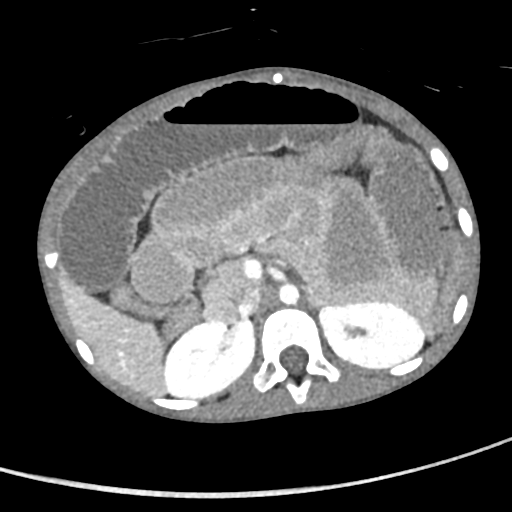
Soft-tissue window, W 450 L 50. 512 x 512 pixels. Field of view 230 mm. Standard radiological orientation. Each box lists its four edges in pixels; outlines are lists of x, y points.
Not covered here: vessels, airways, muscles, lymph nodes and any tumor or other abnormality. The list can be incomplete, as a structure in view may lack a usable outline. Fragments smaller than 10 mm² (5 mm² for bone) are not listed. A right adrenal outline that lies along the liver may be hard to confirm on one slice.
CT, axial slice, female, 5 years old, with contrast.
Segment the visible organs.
Small intestine: outline (236, 79) (317, 86) (344, 94) (358, 104) (361, 119) (348, 135) (304, 150) (285, 145) (270, 152) (292, 172) (353, 178) (367, 193) (370, 171) (388, 151) (401, 144) (415, 147) (441, 192) (450, 223) (447, 252) (438, 274) (420, 280) (391, 275) (353, 289) (339, 290) (326, 281) (295, 241) (283, 236) (262, 235) (200, 268) (186, 293) (169, 303) (151, 301) (141, 295) (132, 284) (128, 271) (113, 286) (101, 291) (87, 291) (71, 282) (60, 267) (57, 227) (64, 203) (81, 178) (128, 129) (202, 90)
Liver: outline (60, 276) (96, 300) (152, 326) (163, 347) (164, 396) (130, 388) (115, 380) (104, 369) (70, 321) (59, 283)
Large intestine: outline (124, 280) (139, 298) (153, 304) (170, 305) (185, 299) (196, 298) (199, 301) (201, 318) (188, 326) (166, 347) (162, 340) (164, 323) (160, 319) (137, 317) (111, 303) (109, 298) (110, 291); outline (367, 125) (386, 128) (398, 141) (397, 144) (389, 147) (370, 167) (364, 168) (358, 161) (355, 161) (340, 169) (320, 173) (305, 173) (291, 169) (283, 163) (285, 156) (301, 154) (313, 148) (339, 141); outline (456, 229) (459, 231) (463, 242) (463, 274) (453, 299) (448, 323) (442, 333) (438, 335) (436, 330) (434, 307) (438, 298) (452, 235)
Right kidney: outline (243, 320) (251, 323) (254, 333) (253, 354) (246, 368) (231, 383) (210, 395) (200, 398) (172, 395) (166, 387) (164, 365) (175, 341) (197, 324) (219, 321) (228, 330)
Duodenum: outline (215, 277) (220, 277) (225, 282) (229, 296) (235, 305) (236, 319) (232, 322) (226, 322) (219, 319) (206, 319) (204, 317) (205, 305) (202, 299) (202, 292) (206, 285)
Pancreas: outline (244, 256) (250, 257) (242, 263) (243, 273) (246, 276) (257, 279) (258, 282) (256, 284) (250, 285) (238, 297) (234, 298) (231, 294) (228, 283) (217, 270) (218, 266) (222, 262); outline (274, 239) (287, 240) (295, 245) (323, 281) (337, 292) (350, 292) (393, 277) (411, 282) (434, 281) (436, 292) (433, 305) (423, 317) (418, 317) (392, 301) (317, 305) (310, 297) (304, 278) (286, 257) (275, 252) (255, 251) (260, 244)
Spinal canal: outline (291, 346) (298, 346) (302, 348) (307, 354) (307, 360) (305, 365) (297, 371) (293, 371) (286, 368) (280, 361) (280, 353) (284, 349)
Left kidney: outline (376, 302) (402, 308) (416, 320) (423, 331) (423, 341) (418, 351) (410, 358) (389, 367) (367, 367) (340, 356) (328, 342) (319, 318) (320, 311) (326, 307)
Spleen: left=422, top=314, right=434, bottom=341
Bones: left=45, top=252, right=57, bottom=267; left=76, top=339, right=93, bottom=363; left=154, top=398, right=197, bottom=410; outline (282, 309) (297, 309) (306, 313) (313, 320) (322, 355) (339, 372) (335, 381) (330, 381) (324, 375) (309, 373) (306, 369) (309, 360) (307, 351) (293, 343) (279, 353) (279, 363) (287, 372) (285, 378) (265, 391) (260, 391) (254, 385) (254, 376) (264, 361) (262, 351) (264, 323) (270, 315); left=287, top=380, right=310, bottom=403; left=390, top=357, right=422, bottom=375; left=430, top=148, right=448, bottom=170; left=453, top=295, right=467, bottom=323; left=458, top=208, right=472, bottom=236
Skin surface: outline (274, 68) (304, 70) (373, 90) (410, 112) (446, 147) (469, 191) (479, 230) (479, 282) (470, 318) (456, 343) (433, 368) (408, 385) (371, 401) (338, 409) (233, 423) (189, 422) (156, 415) (127, 402) (101, 384) (81, 364) (62, 336) (50, 311) (38, 266) (38, 225) (44, 202) (54, 180) (70, 158) (90, 138) (131, 108) (177, 88) (230, 80)